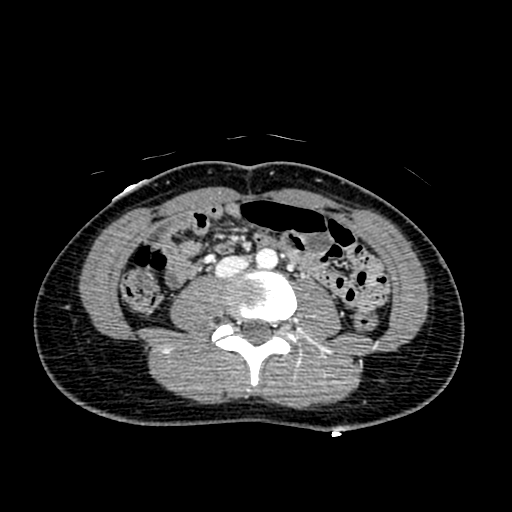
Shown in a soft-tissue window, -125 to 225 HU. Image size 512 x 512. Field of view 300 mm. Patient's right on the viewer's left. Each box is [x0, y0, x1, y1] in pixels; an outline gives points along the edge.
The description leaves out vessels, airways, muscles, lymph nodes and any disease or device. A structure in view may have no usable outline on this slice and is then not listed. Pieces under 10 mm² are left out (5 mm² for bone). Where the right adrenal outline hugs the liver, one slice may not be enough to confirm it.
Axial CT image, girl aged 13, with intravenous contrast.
On this slice:
Small bowel: outline 247,199 293,204 327,214 343,223 381,261 390,287 387,302 374,309 348,307 314,277 295,266 282,251 269,246 257,250 250,227 226,213 221,219 209,222 204,236 191,228 179,229 173,234 174,242 196,238 204,243 204,247 197,257 201,267 199,272 181,289 169,287 164,282 168,264 166,254 151,243 143,243 149,232 183,212 with a hole 336,258 348,259 352,263 352,272 348,275 330,272 329,261; [212, 241, 235, 255]; area 41.1 cm²
Large bowel: outline 144,244 154,246 162,251 166,257 165,267 159,276 160,294 157,306 154,312 147,317 131,312 124,305 118,287 120,276 135,266 133,255; outline 368,310 372,310 377,314 378,324 373,331 368,333 361,333 354,328 352,324 352,315 357,312; area 10.1 cm²
Bone: outline 225,324 228,324 232,328 232,335 238,335 254,347 264,344 275,336 282,338 289,344 289,351 286,354 271,353 264,358 260,364 258,381 255,385 252,385 250,382 249,365 244,357 237,351 225,350 217,346 212,340 213,333 221,325; outline 260,271 280,274 291,286 296,299 296,308 288,318 275,321 246,318 235,305 234,294 238,283 248,275
Body surface (skin): outline 200,160 246,165 274,160 310,164 374,192 411,219 446,262 463,307 463,350 457,369 443,391 409,415 347,431 315,431 257,422 133,425 91,413 66,398 45,373 34,342 34,303 47,270 76,232 117,194 169,168